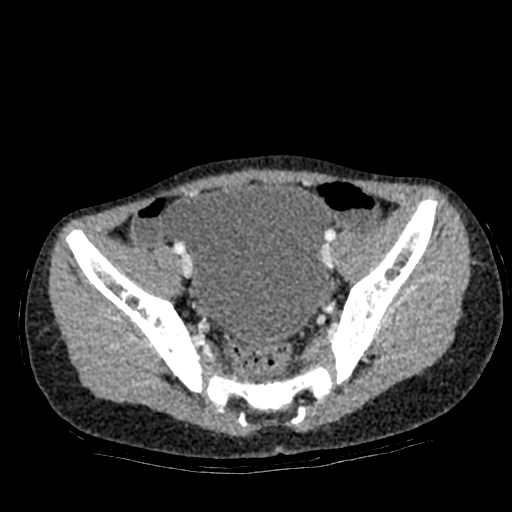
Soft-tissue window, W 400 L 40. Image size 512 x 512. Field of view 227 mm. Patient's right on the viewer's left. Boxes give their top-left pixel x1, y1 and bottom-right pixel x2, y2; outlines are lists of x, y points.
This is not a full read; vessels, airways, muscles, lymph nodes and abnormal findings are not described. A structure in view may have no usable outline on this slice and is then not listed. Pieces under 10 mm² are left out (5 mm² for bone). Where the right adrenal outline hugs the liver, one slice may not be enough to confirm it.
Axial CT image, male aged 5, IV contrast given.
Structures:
[{"structure": "small bowel", "location": ["outline [167, 195, 176, 195, 178, 197, 170, 201, 163, 208, 161, 214, 161, 224, 165, 241, 159, 246, 148, 249, 137, 246, 132, 241, 129, 233, 129, 225, 132, 215, 154, 198]", "x1=311 y1=179 x2=382 y2=228"]},
{"structure": "bladder", "location": ["outline [244, 184, 303, 188, 315, 195, 332, 215, 321, 241, 323, 265, 331, 279, 329, 294, 295, 331, 272, 341, 235, 342, 223, 333, 196, 302, 189, 252, 179, 239, 164, 229, 164, 212, 175, 200]"]},
{"structure": "large bowel", "location": ["outline [281, 340, 288, 340, 291, 342, 293, 348, 290, 355, 283, 355, 276, 352, 259, 352, 234, 360, 228, 354, 225, 346, 226, 342, 236, 345, 249, 345, 270, 343]"]},
{"structure": "rectum", "location": ["x1=237 y1=354 x2=289 y2=378"]},
{"structure": "bone", "location": ["outline [73, 230, 81, 230, 92, 245, 131, 282, 172, 305, 199, 357, 201, 391, 190, 389, 173, 372, 139, 326, 87, 278, 66, 240]", "outline [318, 367, 325, 369, 330, 377, 331, 386, 327, 393, 318, 398, 311, 386, 303, 387, 291, 397, 289, 402, 275, 409, 271, 407, 255, 407, 243, 396, 228, 397, 223, 405, 216, 404, 207, 393, 210, 379, 214, 376, 233, 380, 240, 384, 265, 385, 292, 380]", "x1=239 y1=414 x2=246 y2=426", "x1=292 y1=407 x2=305 y2=424", "outline [428, 199, 437, 203, 425, 249, 388, 304, 373, 337, 350, 374, 338, 383, 331, 340, 350, 291, 380, 264, 420, 203]"]},
{"structure": "body surface (skin)", "location": ["outline [276, 154, 316, 158, 359, 172, 433, 180, 450, 189, 468, 207, 493, 251, 502, 294, 501, 323, 495, 343, 469, 392, 440, 417, 396, 437, 349, 449, 261, 461, 211, 462, 151, 453, 103, 441, 67, 422, 48, 402, 35, 379, 24, 329, 30, 277, 53, 228, 73, 212, 141, 192, 200, 164]"]}]